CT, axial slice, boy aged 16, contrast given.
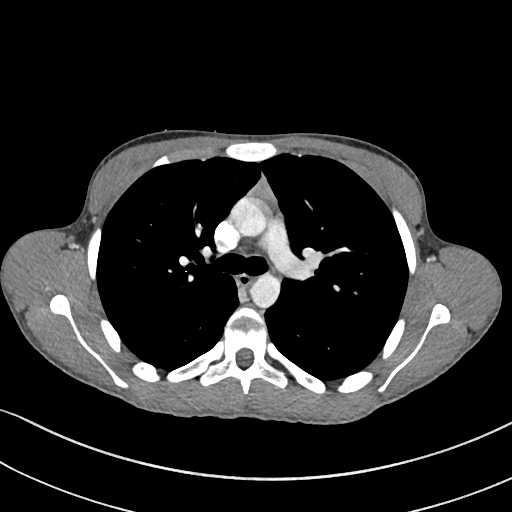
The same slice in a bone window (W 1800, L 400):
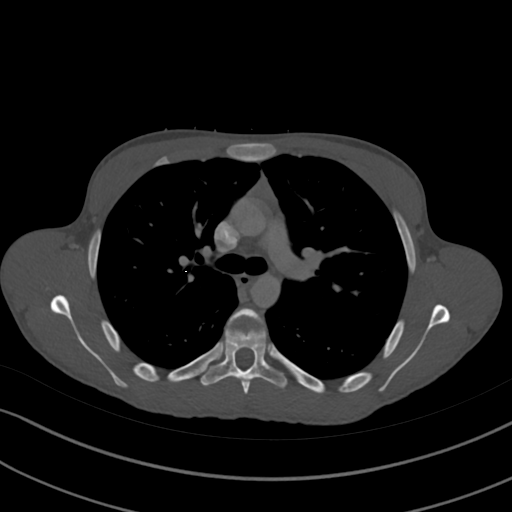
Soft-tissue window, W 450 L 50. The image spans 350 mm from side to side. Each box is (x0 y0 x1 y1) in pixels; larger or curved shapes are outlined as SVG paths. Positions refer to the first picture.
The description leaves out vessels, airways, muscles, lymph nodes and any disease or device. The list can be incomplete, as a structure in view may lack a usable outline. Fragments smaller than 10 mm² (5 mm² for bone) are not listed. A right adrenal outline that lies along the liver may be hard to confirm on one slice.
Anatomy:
The right lung is at outline M212 158H230L258 165L259 178L233 203L213 230V247L204 245L196 250L206 264H215L223 275L233 279L237 306L210 349L178 367L167 369L145 361L132 351L106 314L96 276L102 229L114 205L148 171L185 160L205 162Z with a hole M196 202L195 218L204 227L198 238L193 232L191 217Z with a hole M181 255L193 259L197 265L189 264L183 268L177 261Z. Spinal canal at outline M244 347L251 350L253 358L250 365L243 367L237 364L236 354L239 349Z. The esophagus is at outline M239 275L250 276L255 278L250 287L249 293H247L239 285L236 279Z. Thymus at outline M261 174L264 175L267 181L276 200L275 203H272L261 196L248 194V192L259 181Z. The left lung is at outline M280 154L298 158L319 156L346 166L387 207L403 246L407 285L397 319L374 358L363 368L343 377L320 379L305 371L278 350L268 333L264 315L278 299L282 281L287 278L303 282L315 274L325 258L351 250L344 245L325 253L304 247L299 256L292 250L278 199L258 168L261 162Z; (258 259 267 273). Skeleton: outline M58 294L65 296L67 299L73 322L82 339L101 358L104 363L127 385L126 387L116 384L112 376L103 364L81 344L68 318L62 314L54 313L50 309L49 306L52 298Z; outline M97 230H99L100 232L99 245L97 249V258L95 263V274L93 277H91L88 269V247L93 235Z; outline M103 320L107 321L116 332L119 338V351L114 350L108 343L101 327V322Z; outline M140 362H144L151 365L155 369L158 379L155 381H147L136 375L133 371V368L136 364Z; (155 156 168 165); outline M242 308L252 309L263 322L240 316L229 327L245 333L251 329L257 331L263 328L266 333L265 344H272L290 362L319 380L324 385L321 393L299 383L267 349L263 358L274 370L283 374L287 381L283 387L261 377H254L250 380L247 393H244L241 381L233 376L205 386L200 382L204 371L178 382L168 379L170 372L223 342L231 316Z with a hole M241 347H248L254 353L253 364L244 371L235 363V353Z; outline M242 143L271 144L275 149V152L272 155L259 160H244L233 157L228 154L227 149L230 146Z; outline M359 372H368L371 374L370 380L365 385L355 391L350 392H342L339 390L344 381L349 376Z; outline M436 304H441L447 308L450 314L449 321L432 326L425 335L415 355L395 373L385 388L382 391H379V388L385 383L394 369L410 355L420 342L428 326L432 310Z; outline M400 320H402L404 323L403 332L394 350L385 358L383 356L384 347L395 325Z; outline M394 211L402 217L409 230L413 242L415 250V268L413 272L410 270L408 264L404 244L394 217Z. The outer skin contour is at outline M165 130H204L226 134H331L362 140L389 152L401 160L419 181L427 219L433 231L448 242L479 253L494 268L499 278L501 299L493 321L467 352L429 383L359 419L338 424L158 413L136 407L65 373L31 345L1 295V257L26 234L59 228L73 221L84 205L95 170L113 150L140 136Z.